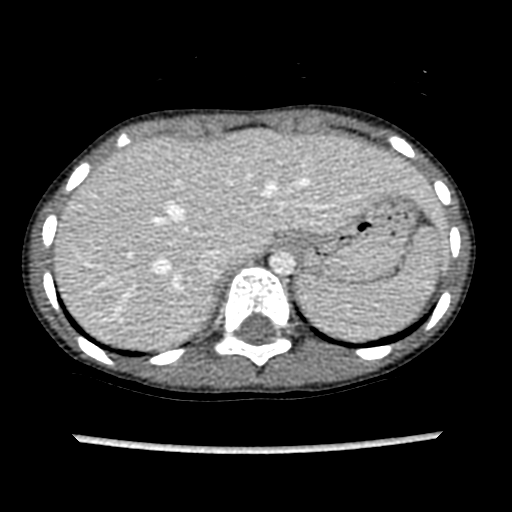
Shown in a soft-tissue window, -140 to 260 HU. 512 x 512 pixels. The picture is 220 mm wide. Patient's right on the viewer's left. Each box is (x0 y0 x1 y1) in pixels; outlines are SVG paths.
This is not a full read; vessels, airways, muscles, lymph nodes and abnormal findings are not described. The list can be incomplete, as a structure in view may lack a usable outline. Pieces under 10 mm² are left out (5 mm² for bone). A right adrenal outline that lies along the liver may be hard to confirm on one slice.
Pediatric CT, axial slice, 4-year-old female, with intravenous and oral contrast.
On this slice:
Spinal canal: (240 313 276 346)
Esophagus: (272 233 301 251)
Liver: outline M255 127H267L280 134L321 133L358 140L383 148L416 168L431 184L446 215L449 236L446 276L443 275L440 237L430 219L415 199L392 193L372 202L332 231H278L263 253L244 259L233 268L221 286L205 326L178 345L132 350L110 345L91 335L67 308L54 272L56 231L62 211L72 195L103 163L150 136L199 141L214 134Z
Spleen: outline M421 228L428 229L436 241L438 270L429 297L406 324L374 338L344 339L324 331L305 314L296 295V284L304 268L344 284L376 280L399 266Z
Stomach: outline M388 197L409 201L416 212L407 247L391 270L376 277L348 281L330 277L304 265V252L310 239L331 236L372 204Z
Bones: (42 215 57 246); (43 272 57 309); (66 163 89 190); (78 337 112 364); (118 135 129 145); (150 349 183 365); outline M252 267L262 268L276 277L288 304L285 325L277 326L261 311L252 310L230 333L236 339L254 346L271 344L278 339L289 341L290 346L287 350L269 357L260 365L245 355L221 354L216 350V346L223 341L227 333L225 305L232 282L243 269Z; (356 346 390 360); (390 137 414 157); (426 292 450 329); (434 181 450 204); (450 227 460 257)
Skin surface: outline M298 104L344 106L385 119L420 142L456 183L471 218L475 255L465 298L444 333L404 365L373 379L324 391L275 394L201 395L155 389L93 369L61 348L41 324L28 301L21 267L29 220L58 174L104 132L144 113L180 108L261 109Z